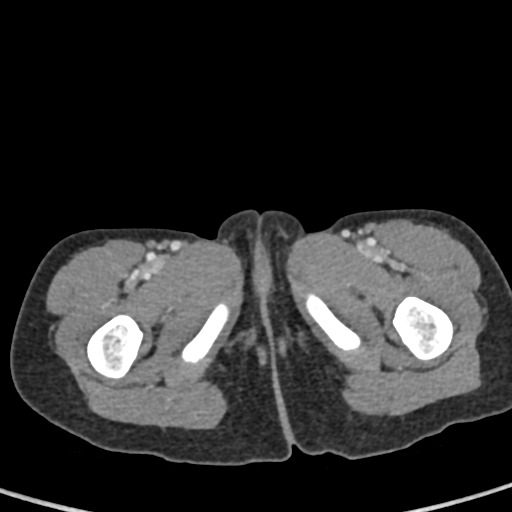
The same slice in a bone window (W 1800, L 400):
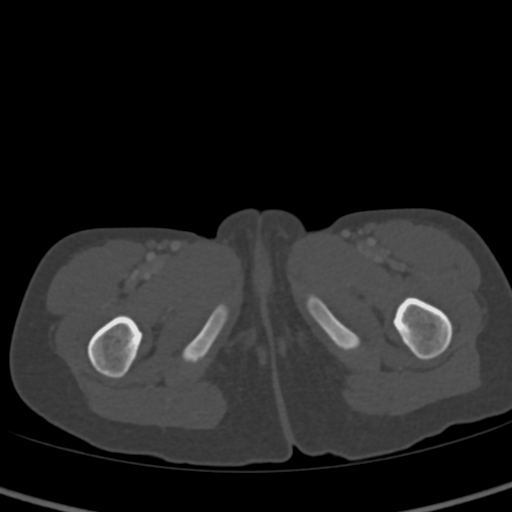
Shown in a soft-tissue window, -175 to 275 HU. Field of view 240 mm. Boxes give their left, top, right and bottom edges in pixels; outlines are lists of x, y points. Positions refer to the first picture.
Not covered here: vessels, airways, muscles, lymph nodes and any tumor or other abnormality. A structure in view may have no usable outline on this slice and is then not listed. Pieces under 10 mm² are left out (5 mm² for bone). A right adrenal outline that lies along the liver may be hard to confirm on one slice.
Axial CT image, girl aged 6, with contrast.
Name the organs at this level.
Right proximal femur and left proximal femur.
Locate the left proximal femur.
Outline (407, 296) (417, 297) (439, 308) (451, 321) (452, 337) (448, 346) (431, 359) (421, 359) (416, 356) (404, 343) (392, 323) (397, 307); 6.0 cm².
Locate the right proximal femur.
Outline (118, 315) (129, 316) (142, 332) (142, 338) (135, 357) (125, 375) (122, 377) (109, 377) (99, 372) (91, 364) (87, 355) (87, 345) (92, 335) (102, 325); 5.6 cm².
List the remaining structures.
- Other bones: outline (220, 304) (223, 304) (227, 309) (227, 316) (221, 329) (203, 357) (196, 362) (186, 361) (182, 357) (182, 353) (185, 347) (199, 333) (212, 312); outline (311, 294) (320, 299) (332, 314) (359, 338) (359, 344) (356, 348) (345, 350) (335, 344) (308, 310) (306, 303) (308, 297)
- Skin surface: outline (390, 209) (435, 210) (459, 219) (480, 237) (510, 278) (510, 412) (456, 425) (404, 449) (363, 459) (301, 454) (274, 463) (208, 466) (117, 453) (91, 445) (38, 414) (21, 397) (14, 384) (10, 349) (24, 295) (44, 256) (70, 235) (103, 228) (162, 228) (208, 234) (229, 217) (247, 210) (280, 211) (309, 227) (320, 228) (350, 214)